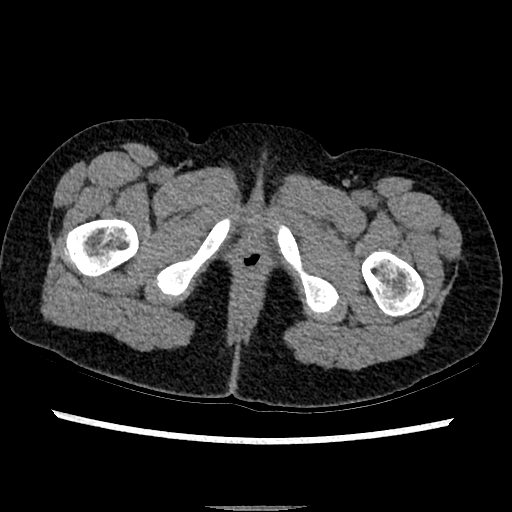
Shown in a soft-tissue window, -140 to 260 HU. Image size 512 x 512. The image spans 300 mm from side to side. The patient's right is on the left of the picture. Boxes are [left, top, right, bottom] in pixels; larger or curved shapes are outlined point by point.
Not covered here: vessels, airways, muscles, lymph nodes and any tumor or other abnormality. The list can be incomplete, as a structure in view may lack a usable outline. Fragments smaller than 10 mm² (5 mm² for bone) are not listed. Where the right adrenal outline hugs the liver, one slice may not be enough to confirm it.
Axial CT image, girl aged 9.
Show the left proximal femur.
Outline 379,252 389,253 403,261 421,279 423,286 421,298 415,307 405,313 389,314 383,311 364,278 362,273 363,263 370,256.
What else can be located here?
Right proximal femur: outline 100,220 120,220 130,224 137,235 138,245 134,254 126,260 106,271 89,275 81,271 75,264 68,251 66,241 70,232 78,226
Rectum: [236, 276, 253, 305]
Other bones: outline 225,219 229,221 226,236 217,249 199,266 191,277 186,288 177,295 164,293 157,284 157,276 159,273 172,264 190,260 197,253 214,226; outline 282,226 289,230 295,240 302,271 309,276 315,276 326,281 336,291 338,298 335,304 327,311 314,311 306,301 301,276 293,265 285,258 280,249 278,234
Skin surface: outline 129,118 173,122 195,138 203,138 233,124 275,124 300,130 333,152 363,148 390,150 422,158 446,169 478,202 499,254 501,298 486,339 469,357 407,389 370,401 311,409 160,393 94,373 27,343 14,331 1,298 1,235 22,191 59,146 90,126